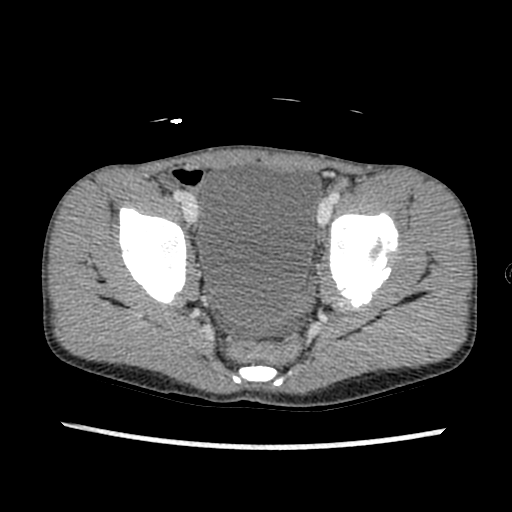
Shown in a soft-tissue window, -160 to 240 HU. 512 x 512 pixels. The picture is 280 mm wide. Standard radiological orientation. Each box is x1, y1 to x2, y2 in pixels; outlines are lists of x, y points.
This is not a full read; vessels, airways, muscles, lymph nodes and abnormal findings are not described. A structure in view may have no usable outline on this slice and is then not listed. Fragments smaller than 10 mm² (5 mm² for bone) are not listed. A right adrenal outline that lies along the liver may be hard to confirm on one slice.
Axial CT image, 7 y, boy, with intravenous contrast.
On this slice:
[{"structure": "small intestine", "location": ["outline [179, 165, 192, 165, 200, 167, 204, 170, 201, 183, 197, 191, 193, 191, 183, 187, 171, 179, 168, 173, 169, 170]"]},
{"structure": "urinary bladder", "location": ["outline [233, 165, 307, 172, 320, 178, 314, 211, 312, 254, 301, 293, 282, 320, 259, 328, 240, 325, 220, 312, 208, 290, 199, 250, 204, 179, 210, 170]"]},
{"structure": "rectum", "location": ["outline [268, 331, 290, 333, 299, 339, 301, 346, 299, 355, 293, 362, 287, 365, 241, 363, 231, 360, 225, 354, 225, 345, 231, 337, 237, 334, 252, 334]"]},
{"structure": "bones", "location": ["outline [121, 208, 132, 208, 143, 215, 163, 218, 177, 225, 183, 233, 186, 251, 184, 284, 167, 303, 158, 301, 147, 293, 124, 263, 119, 241]", "outline [251, 366, 265, 366, 273, 368, 276, 372, 273, 377, 265, 381, 248, 380, 242, 377, 239, 371, 241, 368]", "outline [381, 213, 391, 219, 397, 231, 397, 244, 388, 252, 385, 266, 390, 272, 372, 292, 370, 300, 356, 308, 342, 294, 343, 290, 337, 287, 332, 277, 331, 226, 339, 217, 347, 214]"]},
{"structure": "skin surface", "location": ["outline [226, 145, 277, 147, 358, 162, 408, 166, 429, 174, 449, 188, 469, 218, 477, 262, 476, 331, 471, 349, 463, 361, 436, 377, 371, 397, 335, 405, 291, 408, 248, 402, 215, 403, 159, 393, 83, 371, 57, 357, 48, 344, 43, 327, 41, 264, 48, 224, 62, 196, 80, 178, 104, 166, 145, 162]"]}]